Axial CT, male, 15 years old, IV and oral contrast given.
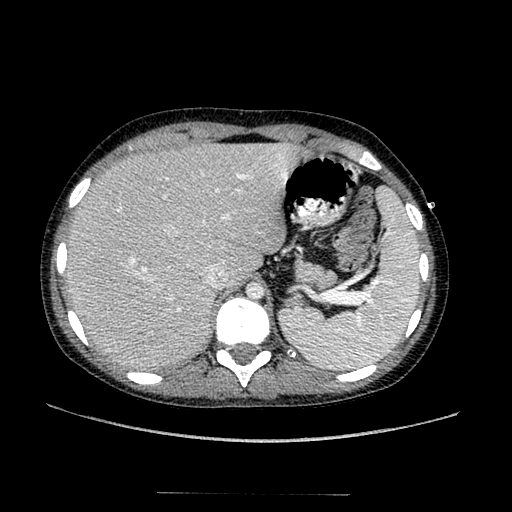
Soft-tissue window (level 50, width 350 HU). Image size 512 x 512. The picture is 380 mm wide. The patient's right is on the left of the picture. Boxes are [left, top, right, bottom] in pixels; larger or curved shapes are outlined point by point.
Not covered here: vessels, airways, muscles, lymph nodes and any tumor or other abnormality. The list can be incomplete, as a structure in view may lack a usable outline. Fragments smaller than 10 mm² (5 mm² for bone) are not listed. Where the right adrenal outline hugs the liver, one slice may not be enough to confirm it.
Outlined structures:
The liver is at outline 232,143 284,143 312,150 287,169 279,188 278,202 285,225 285,238 280,249 265,253 256,270 217,295 212,306 209,339 194,357 177,366 156,371 134,370 111,363 92,346 66,296 64,270 68,263 68,226 72,216 94,179 121,158 161,148; 209.0 cm². Spinal canal: outline 240,341 250,342 257,348 255,354 245,362 237,360 230,353 229,350 233,344. Spleen: outline 380,185 387,186 398,195 415,233 419,251 419,295 401,339 386,355 352,370 321,368 309,362 285,337 278,311 285,307 308,307 329,318 361,306 372,297 379,277 385,234 374,193; 58.9 cm². Stomach at outline 318,156 336,158 350,164 357,172 358,181 347,209 336,221 324,227 307,228 296,225 287,217 282,208 281,192 288,174 295,166; 24.1 cm². The pancreas is at outline 296,259 310,261 313,264 322,264 326,268 332,269 337,275 336,282 330,287 314,289 307,284 295,279 294,263; 5.2 cm². The large intestine is at outline 365,184 373,192 373,209 379,219 374,228 373,240 367,250 368,257 355,272 345,273 336,266 331,237 349,219 354,208 356,194; 13.8 cm². The bones are at outline 62,243 65,245 66,249 66,265 61,273 57,268 56,258 58,247; outline 70,311 73,312 77,317 83,330 87,344 80,339 70,325 68,319 68,313; outline 85,179 89,179 89,185 86,191 81,199 75,205 70,206 69,200 72,192 77,185; outline 130,372 153,373 159,376 161,379 153,384 140,384 127,376; outline 234,298 238,298 250,305 258,305 266,313 269,326 268,332 260,342 255,344 247,341 240,341 233,344 227,344 218,338 216,329 218,312 226,302; outline 219,350 226,351 231,358 238,365 241,366 249,364 259,353 263,351 268,351 270,353 270,357 264,364 257,368 251,374 247,383 245,386 243,386 236,374 230,368 221,364 217,360 216,354; outline 369,365 374,365 376,367 373,372 364,378 354,381 342,381 337,377 339,375 355,371; outline 364,152 369,153 379,164 380,167 377,169 372,169 360,163 359,161 363,156; outline 407,204 410,204 415,207 420,213 422,219 420,229 417,229 411,222 406,210; outline 416,310 420,311 420,318 416,326 407,336 406,332 409,320; outline 422,254 426,256 428,261 428,272 424,280 420,273 420,257. Skin surface: outline 180,108 301,110 335,116 369,130 405,166 430,202 441,228 449,280 437,330 419,361 399,381 372,395 316,407 187,409 150,403 116,391 93,378 62,351 46,318 40,284 42,244 52,209 75,170 107,136 142,116.